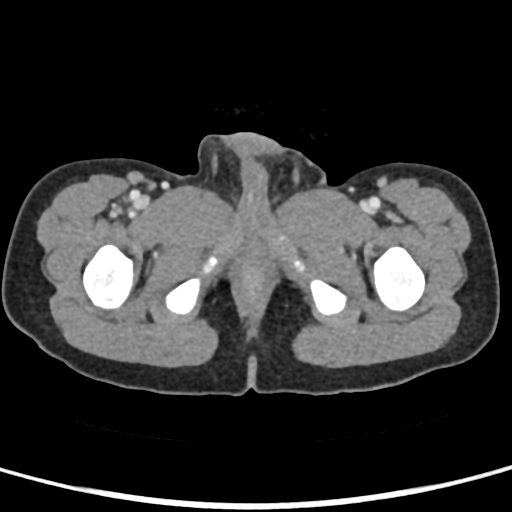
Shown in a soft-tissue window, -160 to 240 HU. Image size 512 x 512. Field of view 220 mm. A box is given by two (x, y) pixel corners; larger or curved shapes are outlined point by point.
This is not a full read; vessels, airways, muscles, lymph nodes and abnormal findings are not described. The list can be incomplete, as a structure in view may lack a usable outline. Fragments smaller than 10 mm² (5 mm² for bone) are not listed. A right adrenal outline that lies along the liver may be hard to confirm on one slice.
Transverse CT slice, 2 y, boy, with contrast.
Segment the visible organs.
| Label | Position |
|---|---|
| Right proximal femur | outline (104, 244) (112, 244) (117, 247) (126, 257) (132, 260) (133, 266) (133, 283) (129, 294) (121, 306) (113, 309) (97, 307) (83, 286) (84, 270) (98, 249) |
| Left proximal femur | outline (393, 246) (400, 246) (407, 251) (422, 271) (425, 280) (424, 290) (420, 299) (412, 307) (404, 311) (395, 311) (388, 308) (380, 299) (374, 282) (374, 261) |
| Other bones | (166, 279)-(199, 313); (311, 280)-(345, 314) |
| Skin surface | outline (227, 131) (256, 132) (295, 146) (334, 178) (345, 178) (379, 164) (405, 162) (441, 168) (461, 179) (482, 207) (497, 263) (499, 312) (493, 333) (484, 346) (456, 365) (370, 391) (325, 395) (174, 395) (120, 387) (87, 377) (44, 351) (1, 312) (1, 255) (24, 199) (43, 176) (64, 164) (95, 158) (134, 159) (181, 171) (193, 164) (209, 137) |